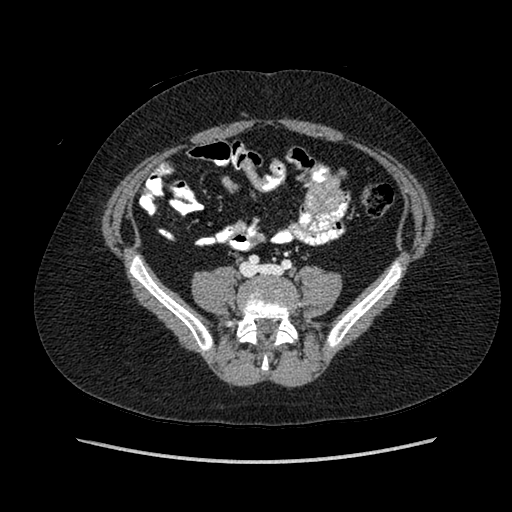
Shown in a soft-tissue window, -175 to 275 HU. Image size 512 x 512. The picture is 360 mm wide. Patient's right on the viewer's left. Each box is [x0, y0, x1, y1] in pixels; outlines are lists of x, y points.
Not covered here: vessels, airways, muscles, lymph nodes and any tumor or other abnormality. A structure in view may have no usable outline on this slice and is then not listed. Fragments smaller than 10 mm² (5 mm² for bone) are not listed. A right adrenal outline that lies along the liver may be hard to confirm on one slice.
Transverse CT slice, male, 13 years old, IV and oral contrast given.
On this slice:
Small intestine: outline 162,162 167,162 173,166 175,168 175,172 173,174 165,174 162,176 161,189 164,195 162,198 154,198 154,202 157,205 157,208 150,215 139,204 139,199 144,193 147,177; [156, 227, 175, 243]; outline 179,178 184,179 186,181 191,190 195,194 196,200 200,204 205,205 206,208 203,211 191,212 181,215 169,203 168,200 173,196 173,194 167,189 167,185; outline 238,139 244,143 247,149 256,151 262,157 263,163 257,170 260,176 271,172 269,165 273,158 280,159 286,169 284,182 268,192 263,192 254,187 240,169 234,169 229,163 218,165 213,161 196,159 185,154 189,148 206,142 217,140 231,142; outline 256,215 261,218 257,228 265,234 266,240 258,244 247,253 240,253 222,243 212,243 202,247 198,247 194,243 194,240 198,238 212,236 216,231 222,229 227,224 231,224 237,219 240,218 247,222; outline 225,174 227,174 229,178 239,186 238,190 235,193 230,192 220,182 219,179; outline 295,144 303,146 315,157 322,158 332,168 346,167 348,173 342,185 351,190 350,206 344,218 346,231 340,238 319,247 297,240 283,244 269,240 274,233 296,219 297,208 306,193 302,183 296,180 300,171 284,158; 53.8 cm². Large intestine: [358, 181, 396, 219]; 5.5 cm². The bones are at outline 136,256 139,258 141,264 155,284 202,324 211,338 211,344 207,349 202,349 191,330 183,321 166,307 130,272 132,261; outline 254,300 255,303 259,301 265,305 271,304 277,305 281,308 286,308 286,319 293,326 297,336 293,338 291,342 288,341 276,344 277,333 280,330 279,326 283,319 281,317 276,318 266,316 257,317 253,320 256,325 256,340 254,343 248,341 240,341 240,338 237,334 239,323 244,319 244,310 247,305; [262, 356, 267, 369]; outline 396,263 400,268 400,276 349,327 339,342 333,346 330,345 328,337 333,328 351,309 370,294 381,283 392,268 392,266. Skin surface at outline 217,70 316,70 337,74 386,99 427,139 477,221 491,251 499,281 499,317 493,339 482,361 461,384 421,405 383,417 297,427 234,427 170,423 134,415 94,399 75,387 57,369 42,344 36,326 34,288 40,263 58,221 95,154 128,115 165,88 191,76.